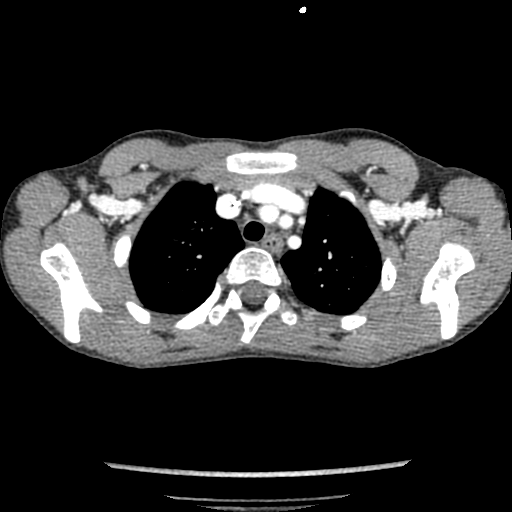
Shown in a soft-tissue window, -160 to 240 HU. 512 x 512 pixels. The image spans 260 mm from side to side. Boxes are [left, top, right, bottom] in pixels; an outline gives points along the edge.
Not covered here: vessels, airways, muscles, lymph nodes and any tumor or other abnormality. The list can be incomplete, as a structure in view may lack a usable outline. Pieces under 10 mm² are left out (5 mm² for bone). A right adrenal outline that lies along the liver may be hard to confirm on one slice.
Transverse CT slice, male aged 8, IV and oral contrast given.
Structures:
| Label | Position |
|---|---|
| Right lung | outline 179,184 210,186 215,195 213,211 220,219 235,224 243,246 216,275 213,288 196,307 182,312 159,311 148,307 140,298 130,272 130,258 144,224 |
| Spinal canal | [242, 281, 266, 305] |
| Esophagus | [264, 234, 282, 250] |
| Left lung | outline 319,190 346,201 359,213 379,253 379,278 375,286 355,309 347,313 318,309 301,299 282,265 284,255 302,246 310,201 |
| Bones | outline 57,243 63,244 71,254 87,292 101,308 100,311 87,307 83,307 80,310 78,316 79,340 76,342 69,340 64,335 65,321 60,290 57,282 43,268 40,262 42,252; [114, 237, 130, 265]; [127, 302, 149, 323]; outline 217,284 220,287 220,292 217,299 212,305 213,308 218,305 223,307 226,304 226,300 229,296 229,293 232,290 238,295 241,305 238,308 229,306 226,309 227,310 225,314 217,324 213,324 210,321 209,317 206,316 201,323 192,328 186,329 178,327 178,322 199,307 213,293; [227, 152, 295, 173]; [227, 248, 280, 285]; outline 273,293 279,299 278,306 273,311 267,312 265,314 265,317 247,343 242,341 241,338 244,332 244,321 240,315 243,314 246,316 253,317 266,313 267,310 264,305 268,297; [282, 312, 296, 324]; [342, 315, 365, 330]; [382, 259, 396, 290]; outline 446,243 459,245 467,250 474,263 474,267 463,273 455,282 454,289 458,297 456,331 448,338 444,338 441,335 441,316 437,303 435,301 423,303 420,299 425,278 438,259 440,249 |
| Skin surface | outline 340,128 363,128 390,136 436,162 488,179 503,195 510,211 510,294 486,320 455,343 424,355 370,368 271,358 134,368 95,359 66,347 42,327 1,279 1,212 13,190 38,172 79,162 124,136 144,130 164,129 206,137 267,140 |